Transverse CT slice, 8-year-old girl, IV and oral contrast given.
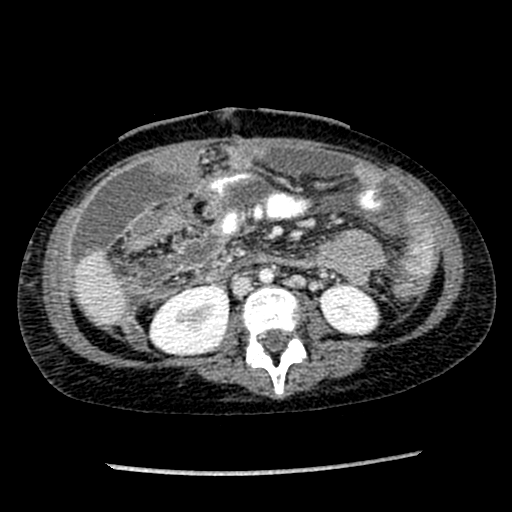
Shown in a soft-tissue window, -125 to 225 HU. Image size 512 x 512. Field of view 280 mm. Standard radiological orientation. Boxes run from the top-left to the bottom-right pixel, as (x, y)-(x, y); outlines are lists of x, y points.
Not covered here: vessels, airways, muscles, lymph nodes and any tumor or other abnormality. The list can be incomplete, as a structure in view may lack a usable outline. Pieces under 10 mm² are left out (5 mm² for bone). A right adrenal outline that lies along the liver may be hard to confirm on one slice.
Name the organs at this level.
Liver, right kidney and left kidney.
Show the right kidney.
Outline (201, 286) (216, 287) (228, 295) (228, 318) (220, 345) (210, 351) (192, 355) (177, 355) (159, 350) (149, 334) (155, 314) (173, 296).
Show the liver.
Outline (100, 249) (105, 250) (106, 260) (111, 272) (128, 301) (125, 317) (112, 326) (96, 323) (80, 304) (75, 289) (74, 273) (78, 262).
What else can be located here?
Left kidney: (320, 285)-(379, 334)
Bone: outline (264, 288) (285, 290) (294, 298) (295, 306) (291, 312) (293, 327) (289, 330) (280, 327) (265, 329) (254, 336) (255, 340) (274, 367) (280, 364) (282, 354) (292, 340) (300, 342) (305, 352) (301, 361) (288, 366) (284, 376) (283, 389) (279, 394) (275, 391) (268, 371) (262, 367) (254, 368) (246, 360) (252, 333) (248, 329) (244, 317) (245, 304) (252, 294)
Body surface (skin): outline (229, 107) (291, 110) (333, 118) (396, 148) (436, 176) (474, 220) (493, 266) (495, 311) (480, 345) (451, 369) (403, 393) (356, 405) (302, 413) (232, 417) (138, 413) (77, 401) (54, 388) (28, 353) (17, 311) (22, 260) (46, 208) (82, 166) (126, 132) (158, 120)